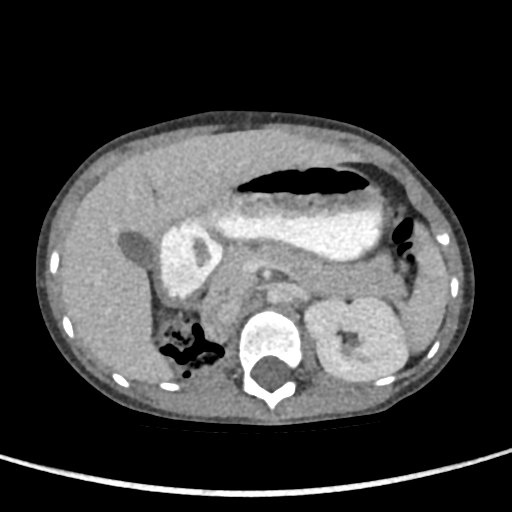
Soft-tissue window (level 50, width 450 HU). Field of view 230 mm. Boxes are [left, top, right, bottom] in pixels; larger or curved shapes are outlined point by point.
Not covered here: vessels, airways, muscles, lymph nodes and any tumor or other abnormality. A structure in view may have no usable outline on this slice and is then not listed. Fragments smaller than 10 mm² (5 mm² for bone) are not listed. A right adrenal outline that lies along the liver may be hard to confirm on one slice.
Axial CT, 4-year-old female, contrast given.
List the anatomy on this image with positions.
Vertebral canal: outline 264,358 275,358 281,361 286,366 288,371 287,379 281,385 271,390 266,389 262,386 252,375 252,370 254,366. The liver is at outline 266,129 308,134 364,155 279,166 252,173 175,216 153,235 138,228 120,228 114,235 119,254 142,269 147,279 149,342 157,355 173,369 173,374 162,381 144,381 112,369 85,344 64,303 62,256 68,229 80,204 115,168 140,153 209,134. Gallbladder: outline 127,229 132,229 141,232 149,236 153,241 155,248 155,262 151,267 146,267 136,263 128,258 120,249 117,242 117,236 121,231. Spleen: outline 419,222 432,235 441,253 447,277 448,297 436,334 422,352 416,353 410,347 400,313 412,296 420,274 415,241 415,228. The stomach is at outline 318,164 356,170 372,179 381,190 387,206 387,222 380,243 369,255 353,262 336,262 278,241 237,241 225,251 207,284 191,303 175,308 159,298 153,280 158,262 156,241 169,224 250,176 278,168. Pancreas: outline 243,243 278,244 335,265 369,263 380,270 399,275 406,295 390,300 372,294 315,294 298,283 286,268 260,257 249,258 243,266 246,274 258,278 258,284 252,292 243,296 215,293 210,287 214,274 227,254. Duodenum: outline 206,290 223,300 218,307 217,316 219,321 228,330 227,337 224,341 219,341 215,339 206,331 202,321 201,314 193,307 193,304 202,296. Small bowel: [367, 244, 396, 270]. The large bowel is at outline 159,309 195,314 205,334 212,341 225,347 226,353 223,361 202,375 191,378 180,376 160,354 153,342 155,317; outline 393,205 403,206 415,216 412,235 416,259 416,276 410,290 406,284 408,263 405,259 397,254 389,241 391,225 390,208. The left kidney is at outline 364,296 381,299 393,309 401,325 409,357 401,368 387,375 366,381 350,381 322,366 303,313 310,304 320,300 337,297 351,304 355,298. The bone is at [50, 252, 58, 272]; [63, 317, 73, 336]; [113, 373, 128, 386]; [160, 382, 178, 390]; outline 265,311 273,311 293,323 298,333 301,353 295,366 270,354 257,360 249,371 249,376 261,388 270,393 287,382 293,383 293,393 282,398 272,408 264,399 248,393 244,389 245,372 239,354 244,327 252,317; [376, 376, 393, 385]; [430, 344, 437, 355]; [437, 234, 448, 244]; [450, 278, 457, 296]. Body surface (skin) at outline 220,110 306,114 363,128 397,148 449,204 461,225 471,255 473,306 456,350 444,367 420,389 385,410 354,418 279,426 194,423 155,417 117,403 86,381 63,356 45,324 36,290 38,239 54,198 83,161 109,141 167,120.